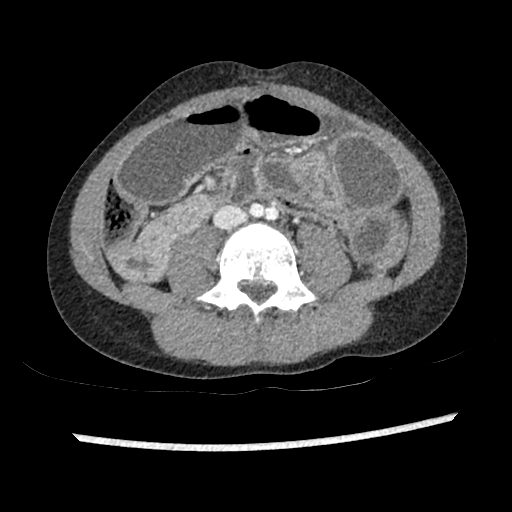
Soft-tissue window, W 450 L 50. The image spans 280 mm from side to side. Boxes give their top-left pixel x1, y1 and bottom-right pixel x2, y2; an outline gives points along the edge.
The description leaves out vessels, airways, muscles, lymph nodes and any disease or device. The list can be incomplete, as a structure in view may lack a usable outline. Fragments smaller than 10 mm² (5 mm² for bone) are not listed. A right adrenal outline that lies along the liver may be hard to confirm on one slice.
Pediatric CT, axial slice, female, 9 years old, with intravenous contrast.
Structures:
Small intestine at outline [260, 93, 286, 98, 313, 111, 323, 123, 326, 141, 346, 130, 356, 130, 374, 137, 389, 149, 401, 170, 403, 191, 398, 201, 397, 224, 385, 249, 371, 261, 360, 263, 354, 260, 349, 248, 350, 232, 355, 222, 350, 214, 280, 191, 267, 191, 245, 204, 228, 203, 218, 207, 202, 225, 175, 241, 169, 247, 166, 270, 161, 280, 145, 283, 120, 276, 105, 253, 129, 246, 144, 226, 169, 206, 140, 201, 122, 189, 117, 167, 127, 149, 164, 122]; about 89.3 cm² on this slice. The large intestine is at outline [111, 174, 114, 174, 116, 185, 123, 194, 147, 206, 149, 209, 135, 237, 129, 244, 117, 249, 105, 250, 102, 248, 100, 242, 100, 222, 105, 185]; outline [274, 193, 282, 194, 301, 202, 344, 214, 353, 220, 353, 224, 350, 229, 346, 231, 331, 225, 312, 221, 299, 215, 283, 213, 278, 205, 270, 198, 270, 196]; outline [404, 218, 407, 219, 410, 225, 406, 250, 403, 256, 394, 266, 383, 275, 378, 276, 371, 271, 370, 265, 390, 245, 401, 220]; about 13.8 cm² on this slice. The skeleton is at outline [255, 224, 277, 230, 289, 242, 299, 279, 313, 294, 313, 300, 301, 304, 295, 310, 283, 310, 274, 305, 255, 314, 245, 303, 230, 310, 197, 298, 221, 279, 217, 258, 222, 254, 226, 242, 237, 232] with a hole [258, 277, 271, 280, 278, 287, 260, 305, 237, 287, 241, 279]. Outer skin contour: outline [218, 61, 257, 67, 313, 62, 340, 70, 374, 94, 437, 161, 461, 208, 467, 253, 457, 301, 444, 321, 428, 336, 396, 353, 346, 357, 303, 373, 191, 379, 116, 361, 87, 345, 67, 326, 54, 303, 47, 273, 48, 235, 66, 186, 88, 155, 155, 88, 188, 68].